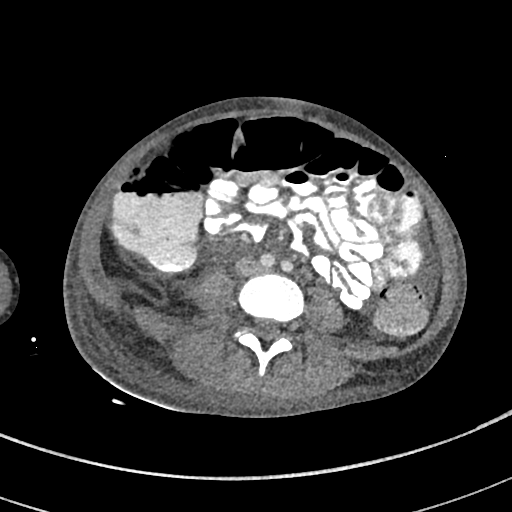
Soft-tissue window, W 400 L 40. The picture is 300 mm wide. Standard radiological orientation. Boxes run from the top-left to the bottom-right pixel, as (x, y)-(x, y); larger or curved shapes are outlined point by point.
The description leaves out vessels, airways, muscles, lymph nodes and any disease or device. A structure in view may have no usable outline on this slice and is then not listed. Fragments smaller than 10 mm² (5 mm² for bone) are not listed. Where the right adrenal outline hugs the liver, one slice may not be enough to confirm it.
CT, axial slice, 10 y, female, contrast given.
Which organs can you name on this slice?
Large bowel and small bowel.
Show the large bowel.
Outline (256, 114) (299, 116) (331, 129) (335, 136) (321, 154) (296, 168) (255, 172) (236, 169) (224, 172) (217, 168) (205, 189) (198, 234) (199, 258) (184, 271) (166, 272) (151, 267) (133, 257) (115, 240) (109, 229) (114, 190) (146, 154) (188, 126) (218, 118); outline (395, 280) (413, 280) (419, 283) (427, 298) (430, 317) (427, 324) (415, 334) (405, 336) (391, 335) (380, 330) (373, 321) (373, 311) (380, 291) (386, 284).
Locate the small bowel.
Outline (339, 135) (371, 146) (393, 160) (416, 189) (423, 206) (424, 263) (421, 275) (387, 281) (368, 311) (353, 309) (340, 300) (335, 290) (312, 267) (310, 259) (291, 249) (293, 233) (289, 229) (269, 227) (259, 243) (254, 242) (246, 231) (221, 242) (207, 241) (201, 236) (208, 187) (216, 178) (217, 170) (222, 173) (297, 170) (320, 157).
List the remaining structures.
Bone: outline (238, 332) (241, 335) (245, 333) (252, 334) (259, 342) (259, 346) (263, 352) (267, 352) (270, 347) (281, 338) (285, 338) (292, 346) (290, 349) (278, 352) (272, 356) (265, 365) (263, 374) (260, 374) (260, 362) (256, 353) (249, 346) (244, 345) (239, 341) (239, 337) (236, 335) (236, 333); (239, 274)-(303, 321)
Body surface (skin): (1, 252)-(19, 322); outline (245, 96) (302, 100) (353, 118) (410, 164) (448, 212) (465, 257) (465, 300) (459, 321) (441, 356) (405, 389) (370, 401) (284, 417) (184, 413) (149, 403) (121, 385) (108, 382) (86, 362) (75, 346) (64, 309) (64, 266) (76, 222) (94, 188) (131, 147) (154, 130) (201, 106)